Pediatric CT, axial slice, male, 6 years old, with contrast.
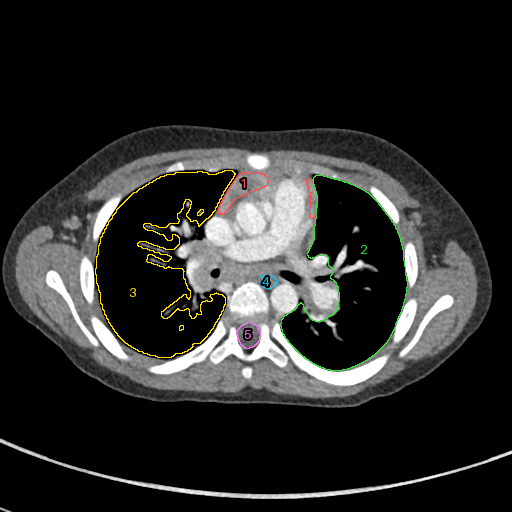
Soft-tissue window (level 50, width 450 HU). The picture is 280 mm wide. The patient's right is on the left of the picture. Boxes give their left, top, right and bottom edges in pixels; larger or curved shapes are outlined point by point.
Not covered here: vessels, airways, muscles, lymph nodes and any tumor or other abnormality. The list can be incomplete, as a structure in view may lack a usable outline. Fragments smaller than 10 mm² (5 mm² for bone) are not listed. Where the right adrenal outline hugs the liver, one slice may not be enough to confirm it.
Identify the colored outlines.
1: thymus
2: left lung
3: right lung
4: esophagus
5: vertebral canal
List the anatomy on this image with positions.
[{"structure": "right lung", "location": ["outline (224, 170) (232, 170) (235, 174) (215, 210) (199, 226) (186, 216) (191, 203) (188, 199) (177, 214) (178, 223) (170, 223) (166, 227) (149, 223) (143, 225) (148, 230) (163, 234) (168, 240) (172, 234) (177, 235) (179, 244) (174, 249) (145, 241) (137, 244) (171, 256) (168, 261) (163, 261) (149, 254) (148, 262) (184, 271) (190, 297) (188, 299) (184, 294) (162, 311) (164, 318) (177, 308) (188, 308) (193, 318) (196, 313) (201, 313) (201, 302) (210, 301) (210, 294) (216, 292) (225, 297) (223, 310) (207, 336) (187, 351) (171, 357) (157, 357) (138, 351) (117, 335) (102, 309) (95, 274) (100, 237) (116, 209) (133, 192) (156, 178) (175, 172) (215, 174)"]},
{"structure": "thymus", "location": ["outline (242, 172) (260, 172) (264, 174) (268, 180) (267, 185) (259, 189) (250, 191) (236, 198) (224, 213) (218, 213) (218, 208) (226, 192) (235, 178)", "left=306, top=178, right=317, bottom=218"]},
{"structure": "vertebral canal", "location": ["outline (247, 322) (255, 324) (260, 331) (258, 342) (254, 346) (249, 348) (245, 348) (240, 344) (236, 334) (237, 329)"]},
{"structure": "esophagus", "location": ["left=259, top=275, right=276, bottom=288"]},
{"structure": "left lung", "location": ["outline (315, 175) (342, 180) (368, 192) (395, 225) (403, 249) (406, 294) (389, 339) (367, 360) (342, 370) (325, 369) (306, 359) (288, 342) (280, 325) (283, 316) (300, 302) (316, 321) (331, 315) (338, 306) (338, 287) (330, 278) (333, 270) (328, 265) (328, 258) (324, 255) (310, 258) (307, 255) (314, 238) (317, 197) (312, 179)"]},
{"structure": "bone", "location": ["outline (51, 270) (56, 272) (60, 277) (66, 291) (73, 302) (80, 321) (94, 337) (97, 342) (96, 345) (93, 344) (83, 332) (75, 320) (70, 307) (63, 296) (47, 284) (46, 275)", "outline (84, 258) (86, 258) (90, 262) (93, 271) (93, 296) (90, 302) (86, 299) (83, 294) (80, 284) (80, 266)", "outline (94, 317) (108, 329) (122, 351) (126, 355) (126, 358) (121, 358) (113, 354) (101, 342) (94, 331) (92, 325) (92, 318)", "outline (117, 197) (119, 198) (119, 200) (116, 206) (108, 217) (97, 237) (94, 238) (93, 229) (99, 212) (110, 200)", "outline (220, 322) (222, 323) (225, 332) (202, 360) (193, 362) (187, 367) (176, 372) (156, 373) (151, 371) (150, 369) (152, 367) (175, 360) (200, 346) (210, 337)", "outline (263, 324) (266, 325) (268, 328) (269, 339) (286, 357) (287, 359) (285, 365) (280, 366) (264, 355) (256, 359) (249, 360) (230, 353) (217, 363) (214, 363) (210, 359) (211, 354) (227, 340) (231, 328) (235, 329) (237, 342) (243, 354) (246, 357) (249, 356) (260, 342) (261, 326)", "outline (249, 282) (256, 284) (261, 289) (267, 300) (267, 308) (265, 311) (254, 311) (252, 314) (242, 315) (230, 309) (230, 301) (234, 292) (242, 285) (247, 284)", "left=248, top=155, right=267, bottom=169", "outline (276, 324) (278, 324) (283, 337) (300, 356) (315, 366) (327, 371) (347, 371) (383, 356) (385, 356) (386, 359) (384, 364) (374, 374) (360, 382) (351, 385) (331, 384) (318, 379) (295, 363) (285, 347) (272, 334) (273, 328)", "outline (373, 187) (380, 191) (396, 209) (398, 214) (398, 220) (396, 222) (373, 195) (371, 191)", "outline (410, 300) (414, 300) (416, 303) (416, 310) (413, 320) (405, 334) (398, 341) (395, 341) (394, 335) (398, 320) (403, 311) (404, 306)", "outline (444, 295) (451, 296) (453, 299) (451, 305) (435, 314) (426, 324) (414, 345) (405, 354) (401, 355) (400, 353) (413, 339) (425, 315) (433, 305)", "outline (409, 243) (414, 247) (417, 260) (417, 275) (412, 285) (410, 285) (408, 279) (405, 262) (405, 248)"]},
{"structure": "body surface (skin)", "location": ["outline (164, 125) (235, 130) (340, 128) (366, 132) (399, 147) (424, 166) (453, 196) (477, 232) (491, 278) (491, 297) (481, 323) (450, 357) (423, 378) (389, 395) (347, 407) (155, 401) (122, 393) (89, 376) (12, 306) (1, 288) (1, 252) (24, 213) (88, 157) (124, 135)"]}]